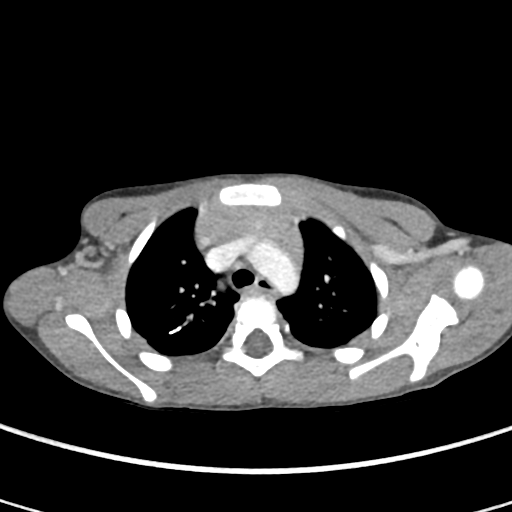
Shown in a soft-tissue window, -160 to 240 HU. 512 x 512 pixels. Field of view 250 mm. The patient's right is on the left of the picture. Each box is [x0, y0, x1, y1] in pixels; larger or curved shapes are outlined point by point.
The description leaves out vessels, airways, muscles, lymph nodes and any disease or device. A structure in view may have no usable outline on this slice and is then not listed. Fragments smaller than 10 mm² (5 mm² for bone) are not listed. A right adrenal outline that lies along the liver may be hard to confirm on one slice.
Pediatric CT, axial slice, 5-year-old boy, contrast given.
On this slice:
Vertebral canal: outline 256,329 261,330 268,337 273,345 273,349 268,354 260,357 250,355 246,351 244,344 246,338
Right lung: outline 188,209 194,213 191,239 215,278 208,297 197,304 201,308 206,305 215,307 216,297 220,295 223,298 230,291 237,295 237,299 231,305 233,314 225,330 210,347 171,355 159,351 132,324 126,303 126,287 132,267 154,233 167,220 with a hole 190,311 194,313 194,320 170,335 167,332
Left lung: outline 309,220 322,224 352,250 369,273 375,292 375,315 371,322 343,343 331,347 310,345 300,340 278,308 279,300 293,296 300,287 306,254 301,225
Thymus: outline 220,206 261,206 279,210 288,215 301,238 301,265 298,267 277,239 268,233 247,232 223,243 206,243 196,230 197,221 205,210
Esophagus: [254, 276, 276, 295]
Bone: outline 70,314 79,314 83,316 89,324 95,338 110,357 124,370 152,389 155,393 155,398 151,401 146,400 142,395 140,389 126,375 108,361 94,343 85,334 71,328 66,323 65,320 66,316; [116, 309, 130, 338]; outline 152,222 154,223 154,226 149,237 136,257 130,262 129,254 131,249 141,233; outline 142,352 154,353 165,357 169,361 170,367 163,371 152,369 141,360 140,354; outline 242,184 258,184 273,186 280,195 280,202 277,205 229,205 221,201 220,192 222,189; outline 260,297 273,306 275,315 273,322 279,327 278,331 281,335 283,346 288,350 300,353 300,356 294,359 282,359 261,375 254,375 235,362 226,360 223,356 234,346 232,339 235,325 238,321 236,318 240,305 249,298 with a hole 255,327 261,328 270,337 274,346 271,353 260,359 251,358 240,349 245,337; [334, 226, 344, 237]; [335, 347, 363, 363]; outline 433,294 444,299 452,307 458,320 454,324 447,325 440,332 438,348 428,362 423,376 413,381 410,379 414,369 414,360 408,353 402,353 375,365 352,379 349,375 351,369 387,354 400,346 411,335 419,316; [370, 263, 387, 297]; [371, 314, 387, 338]; outline 468,267 477,269 481,273 483,279 483,284 479,292 475,296 470,298 461,297 455,291 454,287 454,281 457,274 461,270
Body surface (skin): outline 236,172 287,172 391,190 420,202 455,228 510,242 510,342 435,385 387,399 313,407 191,409 147,405 90,389 59,371 1,314 1,293 16,278 62,256 74,244 82,213 93,198 126,186